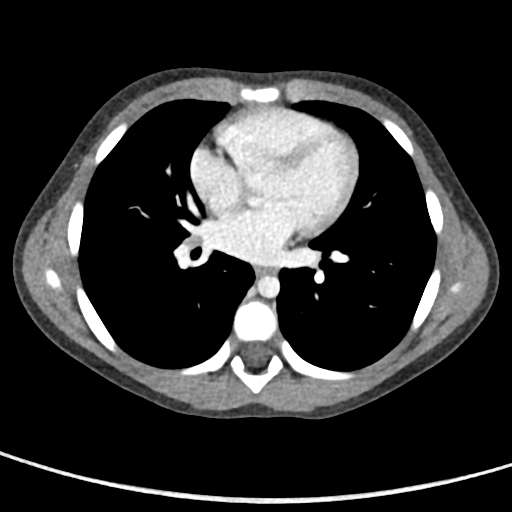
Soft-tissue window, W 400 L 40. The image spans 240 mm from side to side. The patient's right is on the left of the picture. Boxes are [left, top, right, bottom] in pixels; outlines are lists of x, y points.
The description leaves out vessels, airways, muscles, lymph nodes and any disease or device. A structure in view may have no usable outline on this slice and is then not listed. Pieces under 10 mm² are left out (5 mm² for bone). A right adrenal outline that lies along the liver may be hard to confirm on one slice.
CT, axial slice, 5 y, female, with contrast.
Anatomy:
Spinal canal: [242, 342, 268, 366]
Right lung: outline 177,100 219,102 227,108 207,128 191,152 189,181 203,210 186,185 183,196 185,209 196,222 185,217 174,218 188,234 171,254 180,270 188,270 199,268 215,252 220,252 248,264 253,271 253,280 237,304 231,326 214,353 192,365 159,367 123,349 104,324 82,280 80,243 84,205 98,167 143,116 with a hole 170,160 172,161 172,178 170,180 163,170 with a hole 176,191 183,201 183,209 173,199 with a hole 129,205 140,205 153,219 147,220 136,210 122,215
Left lung: outline 308,102 356,108 387,131 411,160 435,236 431,272 405,332 378,359 355,369 329,369 307,361 296,352 280,328 278,295 282,289 282,269 308,268 313,272 313,283 323,284 326,280 321,267 323,260 347,264 352,259 339,249 331,249 324,256 324,251 312,247 311,242 329,230 346,211 360,177 360,151 345,127 321,111 302,106
Heart: outline 259,105 293,110 337,128 352,141 358,170 345,208 322,232 277,253 238,255 222,251 213,244 204,204 190,174 190,160 199,144 219,123 236,112
Esophagus: [257, 267, 273, 276]
Bones: [46, 270, 59, 287]; [68, 204, 82, 253]; outline 79,289 84,293 111,337 113,341 113,349 110,349 103,344 88,325 78,301 77,293; [96, 125, 125, 162]; outline 226,342 229,345 229,354 218,368 195,374 183,373 185,370 202,364 209,360 221,349; outline 236,356 239,357 243,364 243,371 248,375 260,376 266,374 268,372 268,366 274,356 276,356 279,359 282,366 264,384 260,390 255,393 234,371 231,362; [235, 302, 275, 340]; [241, 88, 277, 101]; outline 285,341 290,348 305,362 324,370 346,374 349,376 342,379 324,379 313,377 296,370 283,353 282,344; [385, 121, 412, 153]; outline 436,270 439,273 439,284 436,296 427,315 422,322 415,327 414,317 416,311 426,285; [426, 191, 442, 231]
Skin surface: outline 189,67 256,72 342,72 374,82 404,101 439,144 495,247 499,269 497,289 487,313 473,332 441,361 392,391 344,413 315,419 213,418 173,411 118,386 53,343 30,317 16,289 13,253 20,227 80,132 110,98 150,74